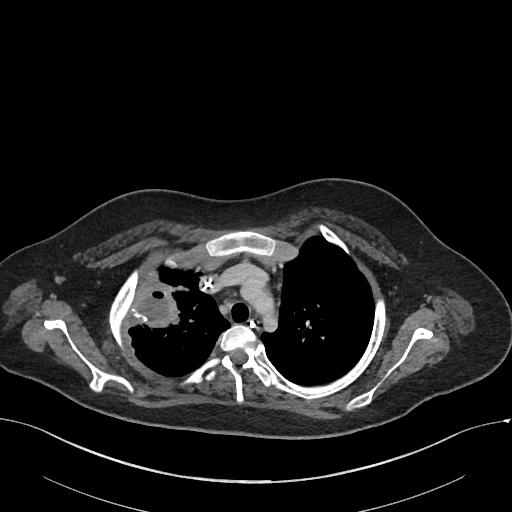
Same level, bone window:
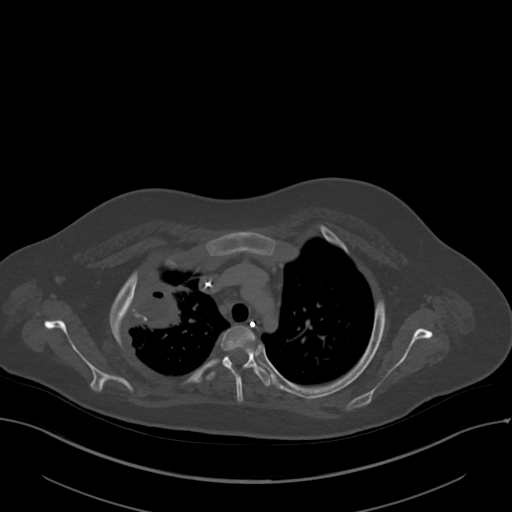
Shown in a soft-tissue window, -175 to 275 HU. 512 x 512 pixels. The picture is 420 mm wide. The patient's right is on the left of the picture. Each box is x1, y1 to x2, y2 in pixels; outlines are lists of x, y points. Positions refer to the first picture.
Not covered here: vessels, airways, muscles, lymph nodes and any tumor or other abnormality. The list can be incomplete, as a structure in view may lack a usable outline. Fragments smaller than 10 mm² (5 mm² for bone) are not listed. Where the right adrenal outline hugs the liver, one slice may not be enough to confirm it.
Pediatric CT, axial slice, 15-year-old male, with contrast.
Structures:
| Label | Position |
|---|---|
| Right lung | outline [163, 268, 196, 274, 198, 290, 213, 299, 219, 313, 228, 322, 228, 327, 217, 336, 205, 360, 182, 375, 159, 373, 141, 361, 130, 333, 138, 326, 153, 330, 180, 323, 181, 312, 175, 294, 191, 290, 182, 283, 164, 281, 160, 276] |
| Spinal canal | x1=230 y1=349 x2=247 y2=363 |
| Esophagus | x1=243 y1=315 x2=263 y2=334 |
| Left lung | outline [315, 236, 340, 248, 363, 275, 373, 299, 373, 324, 365, 349, 351, 368, 330, 381, 303, 385, 287, 379, 274, 366, 266, 354, 261, 336, 278, 328, 285, 264, 294, 260, 304, 243] with a hole [307, 319, 312, 326, 310, 330, 305, 327] |
| Bones | outline [57, 319, 60, 319, 65, 324, 67, 334, 76, 349, 94, 367, 104, 373, 123, 378, 131, 386, 131, 390, 123, 383, 114, 379, 107, 379, 103, 383, 100, 390, 92, 388, 90, 386, 94, 378, 92, 370, 79, 354, 74, 350, 66, 337, 66, 334, 59, 327, 48, 329, 44, 325, 44, 322, 46, 320]; outline [134, 273, 136, 273, 137, 275, 134, 296, 119, 325, 120, 344, 112, 332, 110, 324, 110, 313, 120, 290]; outline [213, 359, 216, 359, 217, 362, 207, 367, 202, 372, 199, 381, 187, 381, 197, 370]; x1=206 y1=232 x2=273 y2=255; x1=207 y1=372 x2=213 y2=379; outline [379, 302, 383, 303, 385, 322, 381, 339, 372, 358, 351, 382, 320, 397, 303, 397, 281, 389, 271, 382, 266, 385, 252, 367, 243, 367, 248, 360, 248, 354, 243, 347, 227, 350, 221, 345, 222, 337, 226, 331, 234, 326, 243, 326, 248, 328, 255, 336, 253, 341, 247, 341, 245, 345, 255, 350, 261, 344, 267, 359, 286, 380, 302, 388, 329, 386, 347, 375, 366, 351, 372, 336, 376, 307]; outline [225, 356, 229, 358, 232, 363, 232, 368, 241, 378, 242, 399, 240, 401, 237, 398, 235, 376, 222, 363, 222, 360]; outline [320, 226, 324, 226, 333, 233, 344, 244, 347, 251, 339, 244, 329, 241, 322, 233]; outline [420, 327, 429, 330, 432, 333, 432, 336, 430, 338, 419, 338, 411, 345, 403, 361, 397, 365, 373, 391, 371, 399, 368, 403, 360, 407, 356, 407, 352, 410, 346, 409, 346, 405, 352, 400, 373, 389, 381, 380, 382, 377, 399, 361, 407, 349, 412, 339, 413, 333] |
| Skin surface | outline [320, 178, 357, 180, 387, 191, 406, 204, 443, 243, 470, 260, 491, 279, 510, 304, 511, 349, 488, 375, 428, 399, 403, 416, 376, 427, 321, 439, 268, 439, 128, 423, 83, 407, 37, 381, 1, 369, 0, 261, 3, 258, 56, 234, 94, 208, 129, 192, 163, 188, 222, 201, 237, 201] |